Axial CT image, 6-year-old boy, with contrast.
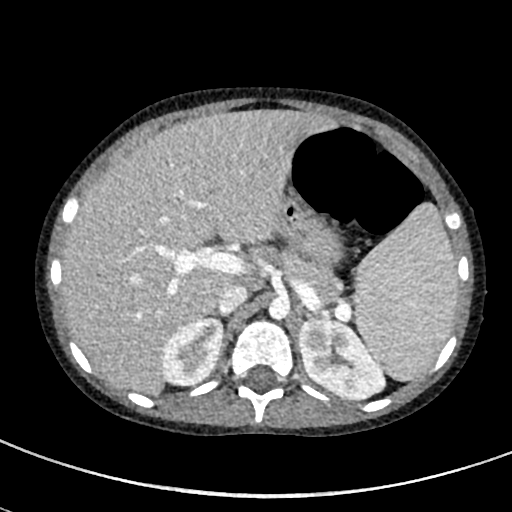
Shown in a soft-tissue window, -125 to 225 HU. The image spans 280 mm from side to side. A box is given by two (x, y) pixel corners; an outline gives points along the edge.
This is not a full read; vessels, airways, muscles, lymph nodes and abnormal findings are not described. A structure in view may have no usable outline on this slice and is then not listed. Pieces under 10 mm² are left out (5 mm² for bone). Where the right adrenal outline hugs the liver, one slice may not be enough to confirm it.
Outlined structures:
Spinal canal: outline (256, 366) (266, 366) (270, 368) (275, 374) (275, 383) (270, 390) (265, 392) (258, 392) (249, 385) (249, 372) (252, 368)
Liver: outline (258, 110) (320, 114) (336, 123) (304, 134) (294, 145) (273, 215) (272, 239) (248, 243) (243, 247) (263, 276) (260, 288) (227, 316) (192, 319) (167, 337) (161, 355) (163, 384) (157, 395) (145, 395) (110, 382) (96, 370) (74, 336) (65, 304) (64, 254) (86, 195) (105, 171) (163, 130) (206, 116)
Spleen: outline (423, 202) (431, 203) (439, 214) (455, 269) (457, 300) (449, 329) (431, 367) (416, 378) (399, 381) (382, 367) (357, 329) (354, 276) (364, 257)
Stomach: outline (284, 194) (328, 225) (338, 235) (345, 248) (345, 253) (336, 266) (329, 266) (291, 247) (278, 238) (275, 232) (275, 217)
Pancreas: outline (259, 245) (289, 248) (321, 263) (342, 282) (340, 294) (332, 302) (326, 303) (309, 282) (298, 277) (287, 275) (278, 267) (249, 251) (252, 247)
Large intestine: outline (337, 126) (348, 126) (369, 136) (376, 146) (376, 153) (384, 150) (393, 154) (423, 185) (422, 200) (383, 235) (363, 230) (355, 214) (346, 221) (319, 213) (300, 196) (291, 182) (289, 164) (298, 143) (313, 132)
Right kidney: outline (203, 318) (215, 319) (222, 325) (219, 352) (212, 370) (205, 378) (191, 385) (170, 383) (163, 374) (163, 349) (166, 341) (184, 324)
Left kidney: outline (310, 319) (330, 319) (347, 326) (381, 369) (385, 378) (383, 389) (366, 398) (352, 400) (340, 397) (315, 382) (304, 367) (299, 344) (300, 330)
Bones: (51, 260)-(61, 284); (63, 200)-(77, 221); (70, 343)-(90, 371); (128, 393)-(152, 407); (191, 381)-(216, 395); outline (257, 322) (273, 324) (286, 337) (291, 357) (291, 366) (285, 375) (281, 375) (272, 367) (273, 362) (257, 362) (239, 374) (235, 372) (232, 362) (239, 337) (248, 326); outline (241, 386) (248, 388) (260, 396) (274, 389) (281, 389) (283, 393) (281, 397) (272, 398) (268, 401) (264, 407) (261, 419) (257, 421) (256, 411) (252, 401) (248, 397) (242, 397) (239, 395) (238, 392); (303, 385)-(327, 400); (364, 399)-(390, 411); (436, 338)-(455, 368); (446, 214)-(459, 227); (458, 257)-(468, 279)
Skin surface: outline (242, 86) (336, 92) (386, 110) (427, 144) (469, 202) (485, 258) (486, 291) (481, 325) (462, 368) (441, 393) (417, 411) (381, 427) (334, 437) (180, 435) (132, 423) (109, 413) (71, 381) (54, 356) (36, 306) (34, 266) (46, 212) (63, 182) (100, 140) (142, 108) (185, 92)